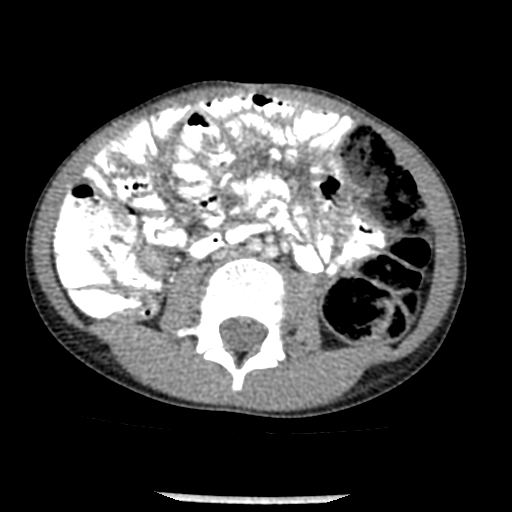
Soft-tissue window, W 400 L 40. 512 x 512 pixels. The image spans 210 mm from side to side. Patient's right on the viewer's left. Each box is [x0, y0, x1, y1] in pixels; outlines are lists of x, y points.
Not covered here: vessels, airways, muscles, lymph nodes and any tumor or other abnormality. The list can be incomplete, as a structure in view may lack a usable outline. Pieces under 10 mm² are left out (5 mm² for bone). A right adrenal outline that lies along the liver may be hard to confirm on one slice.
Axial CT, male aged 6, IV and oral contrast given.
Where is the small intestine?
Outline 241,92 274,94 353,118 337,143 335,160 356,201 383,232 384,243 380,249 327,276 300,269 287,240 274,230 250,235 234,245 215,250 202,260 172,258 145,239 140,218 132,205 107,194 86,176 86,166 95,153 140,118 166,108.
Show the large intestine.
Outline 77,178 84,179 106,198 128,206 137,218 144,241 167,258 167,279 161,303 157,311 143,321 122,324 88,315 75,304 61,282 54,257 54,235 62,199; outline 357,122 372,124 392,144 423,191 432,220 431,254 415,320 399,341 376,347 353,347 342,342 324,325 319,303 323,291 335,277 377,254 387,244 384,231 350,188 338,162 340,143.
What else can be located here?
Bones: outline 243,258 266,263 281,276 284,293 280,301 282,317 278,329 284,357 273,367 248,371 241,388 235,390 232,388 232,374 220,363 205,359 204,354 196,350 198,336 195,333 179,335 178,331 200,324 201,303 210,278 228,262 with a hole 236,315 254,317 269,331 259,352 238,369 222,349 217,327 222,320
Skin surface: outline 212,80 298,84 341,96 408,137 443,177 463,227 465,283 457,311 442,343 431,358 402,383 353,407 308,418 274,419 191,409 144,396 103,376 69,352 42,320 28,286 25,242 34,207 54,172 85,138 119,114 173,88